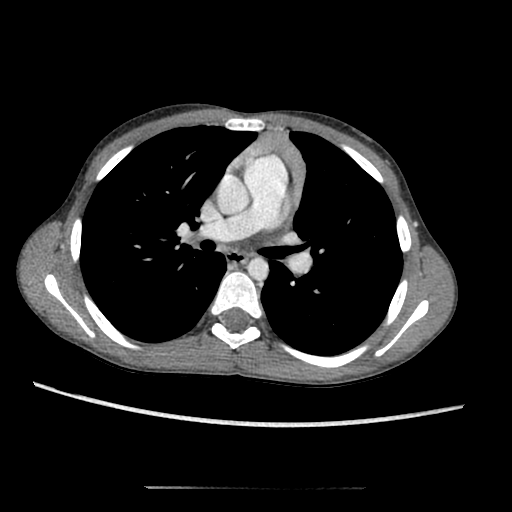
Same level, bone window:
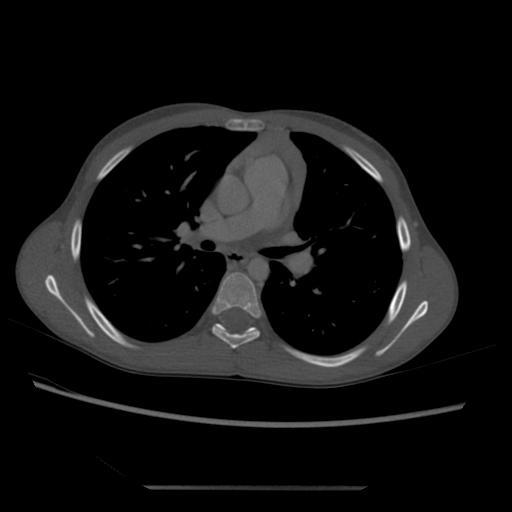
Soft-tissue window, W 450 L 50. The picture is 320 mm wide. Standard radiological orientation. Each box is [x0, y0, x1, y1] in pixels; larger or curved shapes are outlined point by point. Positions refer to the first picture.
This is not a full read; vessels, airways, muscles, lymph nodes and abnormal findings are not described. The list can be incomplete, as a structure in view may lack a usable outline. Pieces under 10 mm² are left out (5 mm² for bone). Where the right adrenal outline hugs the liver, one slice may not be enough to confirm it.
Pediatric CT, axial slice, 10-year-old boy.
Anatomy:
Right lung: outline 194,126 218,126 232,132 255,134 254,139 226,165 199,206 199,213 193,217 194,224 182,221 173,231 178,238 173,247 175,250 183,244 200,250 205,240 211,241 213,251 225,259 225,270 209,304 190,329 164,341 142,341 121,331 90,294 80,264 82,221 96,187 135,148 163,132 with a hole 193,171 194,176 180,191 183,181
Spinal canal: [226, 307, 247, 329]
Esophagus: [226, 250, 249, 268]
Thymus: outline 265,130 286,131 288,133 287,137 297,148 305,163 305,177 299,202 295,211 293,174 286,162 277,153 272,151 261,153 251,157 233,169 230,170 227,168 229,164 245,148 252,144 259,137 261,132
Left lung: outline 293,132 314,134 332,144 383,189 393,211 395,234 401,251 401,274 383,318 362,341 332,355 309,353 286,342 272,328 262,304 262,289 270,275 272,261 281,263 291,273 291,286 315,265 309,239 302,238 294,228 307,170 302,152 290,138
Skeleton: outline 48,274 51,274 55,278 61,296 66,303 82,319 87,327 93,332 93,337 91,337 85,331 69,310 47,290 44,280; [70, 220, 81, 260]; outline 86,297 91,301 122,337 128,343 136,347 128,347 122,345 114,341 104,333 88,311 85,303; outline 128,147 130,147 129,151 105,175 100,179 97,179 98,173 103,166 115,154; [212, 272, 261, 317]; outline 217,323 221,324 230,334 242,334 249,327 252,326 259,331 259,335 250,341 242,343 235,348 232,348 228,343 212,332 212,327; [226, 118, 262, 129]; outline 364,346 365,349 357,357 347,363 336,367 323,367 309,363 296,357 285,349 285,347 287,347 307,355 331,358 342,356; outline 344,146 351,148 364,157 379,172 382,177 382,181 377,180 367,172 344,149; outline 423,300 426,300 428,302 428,309 425,314 410,324 382,354 376,355 375,353 378,350 386,346 396,336 414,310; outline 404,280 407,283 404,301 395,318 390,323 388,323 388,311 390,304 396,290; [397, 216, 411, 251]
Outer skin contour: outline 183,103 209,104 242,112 314,112 345,122 374,140 398,166 423,222 453,270 457,299 447,324 421,350 396,367 364,381 333,387 281,385 235,375 186,377 135,373 109,365 53,332 20,292 16,267 22,246 61,205 90,153 110,132 151,110